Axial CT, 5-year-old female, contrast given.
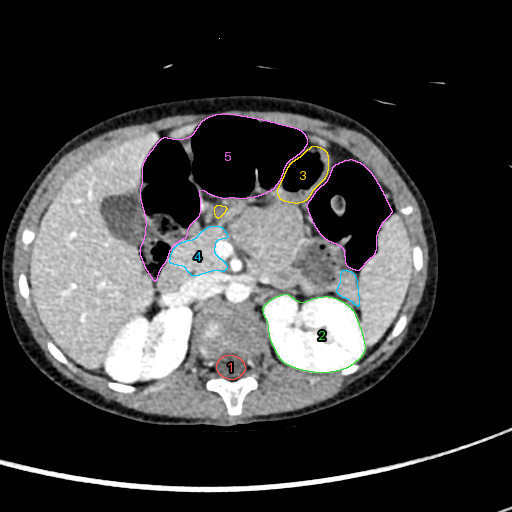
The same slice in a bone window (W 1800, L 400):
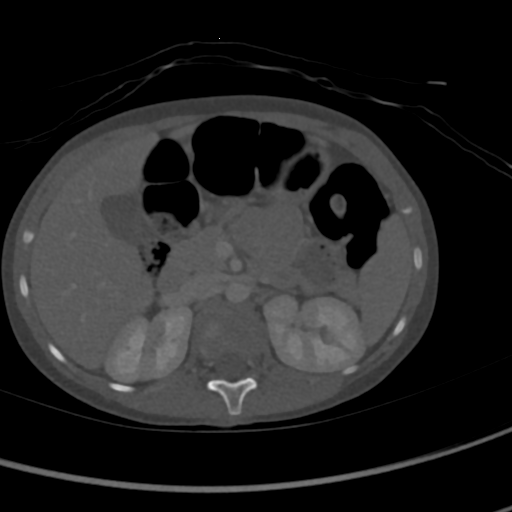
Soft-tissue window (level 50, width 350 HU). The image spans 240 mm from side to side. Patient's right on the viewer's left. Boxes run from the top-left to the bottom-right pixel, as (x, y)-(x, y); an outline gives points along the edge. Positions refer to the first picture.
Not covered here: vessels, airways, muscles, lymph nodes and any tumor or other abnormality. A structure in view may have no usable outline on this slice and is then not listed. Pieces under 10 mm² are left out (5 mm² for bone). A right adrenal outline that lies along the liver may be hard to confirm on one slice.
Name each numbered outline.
1: spinal canal
2: left kidney
3: stomach
4: pancreas
5: large intestine
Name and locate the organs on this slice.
| Structure | Location |
|---|---|
| Spinal canal | (216, 355)-(245, 379) |
| Liver | outline (151, 133) (155, 133) (158, 139) (141, 161) (138, 188) (135, 191) (109, 192) (99, 202) (99, 214) (109, 234) (137, 253) (152, 284) (151, 301) (119, 326) (108, 343) (101, 364) (96, 368) (85, 367) (59, 347) (40, 317) (30, 284) (34, 244) (51, 202) (81, 167) (112, 148); (169, 123)-(195, 137) |
| Gallbladder | (100, 194)-(143, 244) |
| Spleen | outline (394, 214) (403, 221) (409, 238) (411, 252) (409, 282) (392, 321) (380, 338) (368, 345) (362, 326) (360, 273) (377, 254) (380, 231) |
| Stomach | (214, 205)-(227, 218); (277, 146)-(328, 203) |
| Pancreas | (169, 226)-(228, 276); (336, 270)-(359, 306) |
| Duodenum | (158, 264)-(187, 293); (188, 227)-(198, 236) |
| Small intestine | outline (263, 203) (297, 206) (312, 237) (320, 237) (341, 249) (344, 265) (332, 294) (277, 291) (268, 278) (249, 271) (228, 231) (218, 222) (231, 207) |
| Large intestine | outline (222, 113) (297, 128) (305, 134) (307, 144) (286, 164) (278, 183) (266, 193) (247, 198) (221, 198) (200, 190) (199, 216) (189, 226) (186, 237) (171, 248) (154, 281) (139, 251) (146, 225) (140, 199) (143, 162) (161, 138) (186, 138) (202, 120); outline (349, 159) (360, 162) (372, 173) (392, 210) (377, 232) (374, 255) (359, 270) (348, 267) (343, 249) (319, 233) (307, 208) (308, 201) (327, 180) (332, 167) |
| Right kidney | outline (179, 306) (188, 307) (192, 315) (187, 350) (181, 363) (169, 374) (156, 379) (123, 383) (112, 378) (104, 367) (104, 361) (120, 328) (135, 316) (141, 315) (150, 322) (158, 313) |
| Left kidney | outline (282, 294) (288, 294) (300, 302) (328, 296) (351, 307) (365, 343) (361, 357) (346, 368) (330, 372) (307, 371) (284, 363) (270, 341) (262, 310) (269, 300) |
| Skeleton | (19, 275)-(28, 297); (22, 230)-(34, 243); (48, 343)-(65, 362); (109, 383)-(133, 392); outline (247, 377) (252, 377) (256, 381) (257, 386) (254, 389) (250, 390) (244, 396) (241, 406) (241, 412) (236, 415) (231, 415) (228, 412) (228, 408) (221, 395) (216, 391) (209, 390) (206, 385) (211, 379) (224, 379) (232, 383); (342, 365)-(357, 374); (392, 317)-(405, 335); (413, 247)-(422, 269) |
| Outer skin contour | outline (232, 96) (288, 98) (330, 108) (362, 124) (388, 148) (423, 197) (435, 232) (437, 286) (427, 325) (409, 352) (376, 384) (341, 403) (301, 417) (221, 427) (144, 423) (102, 411) (54, 383) (20, 345) (1, 301) (1, 239) (34, 179) (52, 156) (79, 133) (107, 118) (143, 106) |